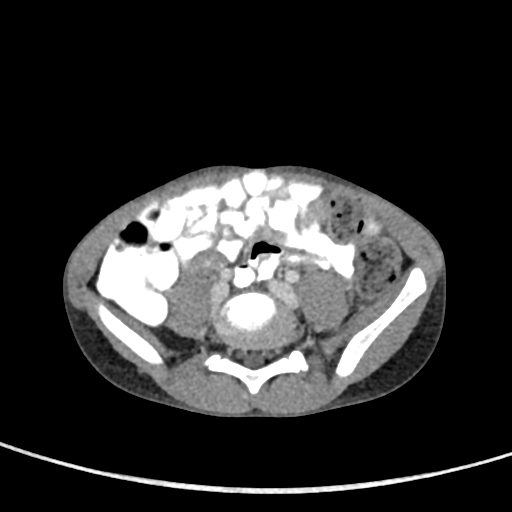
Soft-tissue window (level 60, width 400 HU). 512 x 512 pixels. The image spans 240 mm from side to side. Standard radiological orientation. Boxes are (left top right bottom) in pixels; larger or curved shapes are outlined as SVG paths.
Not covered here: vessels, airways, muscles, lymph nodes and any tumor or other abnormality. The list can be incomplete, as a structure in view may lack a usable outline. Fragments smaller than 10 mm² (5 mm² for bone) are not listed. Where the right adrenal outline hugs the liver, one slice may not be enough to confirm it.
Pediatric CT, axial slice, boy, 5 years old, with contrast.
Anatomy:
Large intestine: outline M131 218L141 220L150 233L148 242L133 266L141 275L144 284L150 290L161 293L167 301V316L164 322L155 328L139 321L116 302L103 297L95 290L96 278L108 246L117 230Z; outline M325 184L346 194L358 196L365 203L367 216L363 230L358 237L347 244L339 245L335 243L324 231L318 220H306L309 203L325 190Z; outline M378 236L391 238L398 244L401 252V270L395 282L383 295L371 303L359 302L352 299L349 294V283L356 272L355 253L358 248L370 243Z
Small intestine: outline M252 170H266L321 184V193L306 205L304 220L307 223L316 221L337 246H347L360 237L368 220V205L379 216L387 232L356 248L352 259L355 271L347 282L334 268L281 264L271 279L238 288L233 284L234 267L227 265L214 279L182 272L170 288L162 291L150 288L134 265L152 237L149 226L136 216L138 212L161 196L177 195L190 186L226 181Z
Bones: outline M101 306L108 310L122 323L145 340L158 354L160 361L157 363L147 361L110 331L100 317L99 308Z; outline M294 351H298L302 355L305 360L306 367L299 371H289L273 375L268 378L254 393L251 392L245 383L238 377L225 372L214 371L206 364V361L211 356L217 355L245 368L257 370L287 357Z; outline M250 292L263 294L270 298L275 307V311L272 316L259 328L253 330L240 329L229 321L223 310L229 300L241 294Z; outline M414 269H419L423 274L425 280V289L423 292L409 303L375 337L362 354L353 370L347 375H340L337 372V367L349 342L358 332L376 320L393 303Z
Skin surface: outline M215 164H294L324 170L382 196L429 230L441 249L445 264V311L437 343L413 377L375 399L318 413L292 417H220L138 397L114 385L93 367L76 341L64 304V271L72 251L94 225L122 204L176 176Z